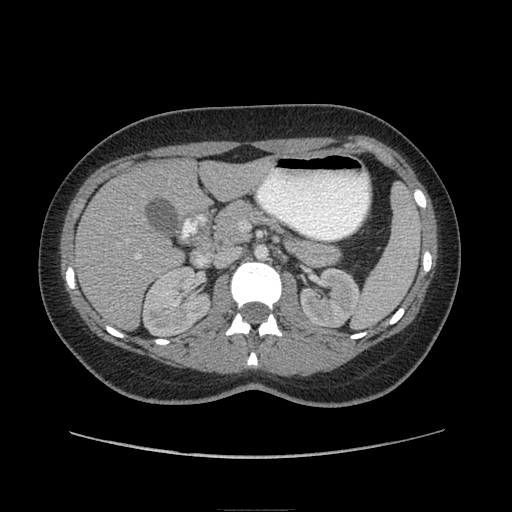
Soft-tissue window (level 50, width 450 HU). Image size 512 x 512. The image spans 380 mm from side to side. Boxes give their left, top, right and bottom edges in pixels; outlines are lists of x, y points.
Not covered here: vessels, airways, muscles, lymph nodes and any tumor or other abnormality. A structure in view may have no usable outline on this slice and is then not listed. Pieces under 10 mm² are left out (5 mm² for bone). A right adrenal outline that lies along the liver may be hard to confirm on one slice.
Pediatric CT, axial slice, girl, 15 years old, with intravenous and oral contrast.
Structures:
Liver: outline (270, 155) (273, 161) (256, 186) (235, 199) (223, 200) (214, 196) (198, 176) (199, 187) (213, 201) (207, 207) (183, 216) (165, 195) (154, 195) (145, 202) (143, 215) (147, 224) (168, 238) (174, 247) (180, 248) (184, 259) (149, 282) (141, 299) (140, 321) (136, 329) (130, 331) (114, 325) (91, 305) (78, 280) (74, 247) (84, 211) (105, 183) (136, 165) (156, 160) (190, 158) (239, 164)
Right kidney: outline (180, 266) (189, 266) (193, 269) (195, 288) (208, 297) (208, 309) (193, 325) (178, 334) (155, 335) (144, 323) (146, 296) (159, 278)
Gallbladder: left=145, top=197, right=179, bottom=236
Stomach: left=177, top=211, right=213, bottom=245; outline (330, 153) (357, 158) (369, 175) (372, 191) (369, 211) (351, 235) (329, 241) (313, 239) (257, 205) (256, 192) (277, 159)
Duodenum: left=191, top=233, right=216, bottom=267; left=283, top=236, right=298, bottom=252
Pancreas: outline (240, 200) (248, 203) (264, 214) (278, 225) (280, 230) (276, 230) (269, 224) (264, 222) (254, 222) (246, 218) (242, 218) (236, 222) (235, 242) (230, 245) (220, 244) (217, 239) (217, 217) (226, 206)
Small bowel: left=298, top=242, right=341, bottom=267
Left kidney: outline (327, 268) (337, 268) (346, 272) (353, 279) (359, 290) (359, 296) (354, 309) (345, 321) (337, 327) (327, 327) (312, 321) (304, 313) (300, 304) (300, 291) (303, 288) (310, 289) (315, 286) (319, 282) (320, 274)
Spleen: outline (398, 180) (407, 186) (419, 221) (419, 252) (415, 272) (404, 294) (383, 317) (367, 327) (355, 329) (352, 320) (362, 289) (390, 241) (393, 221) (392, 186)
Bone: left=66, top=268, right=74, bottom=288; left=106, top=326, right=123, bottom=337; left=155, top=339, right=168, bottom=344; outline (238, 314) (241, 316) (243, 322) (249, 324) (249, 330) (247, 333) (235, 332) (227, 335) (226, 332) (231, 327) (235, 317); left=231, top=262, right=281, bottom=307; left=247, top=353, right=257, bottom=365; outline (270, 314) (273, 316) (281, 335) (267, 333) (260, 335) (258, 330) (259, 327) (267, 320); left=351, top=332, right=365, bottom=338; left=389, top=308, right=403, bottom=323; left=414, top=190, right=425, bottom=207; left=423, top=252, right=431, bottom=271
Body surface (skin): outline (266, 104) (334, 104) (367, 112) (399, 131) (433, 167) (453, 206) (461, 248) (457, 288) (435, 341) (418, 366) (399, 385) (380, 397) (354, 405) (305, 405) (255, 389) (185, 405) (150, 403) (117, 392) (93, 375) (70, 351) (55, 331) (44, 307) (38, 278) (38, 254) (42, 227) (54, 195) (69, 172) (93, 147) (133, 122) (175, 110)